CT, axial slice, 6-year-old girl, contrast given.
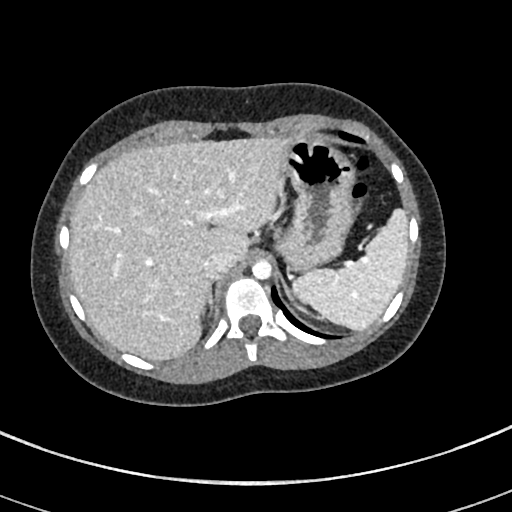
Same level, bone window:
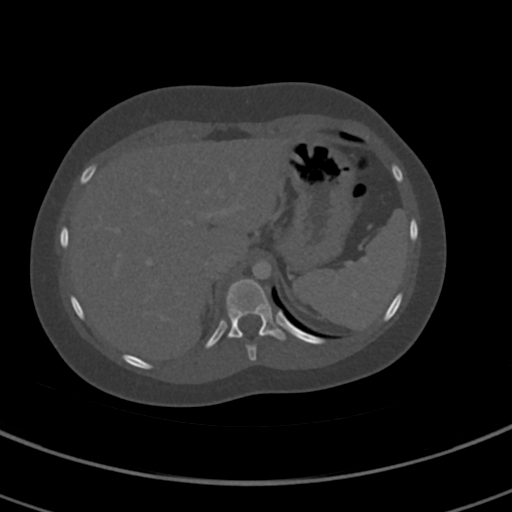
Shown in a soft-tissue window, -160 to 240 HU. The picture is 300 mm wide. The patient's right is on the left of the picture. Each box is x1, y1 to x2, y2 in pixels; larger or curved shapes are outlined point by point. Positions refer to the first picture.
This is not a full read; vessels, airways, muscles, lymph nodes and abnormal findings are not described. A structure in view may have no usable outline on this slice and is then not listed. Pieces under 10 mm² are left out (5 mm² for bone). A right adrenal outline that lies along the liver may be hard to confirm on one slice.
Structures:
Spinal canal: x1=238 y1=313 x2=261 y2=334. The left lung is at x1=273 y1=292 x2=281 y2=306; outline [286, 313, 289, 313, 308, 330, 300, 328, 295, 325, 287, 317]. The liver is at outline [250, 138, 292, 139, 283, 163, 278, 206, 263, 226, 247, 234, 248, 246, 243, 258, 207, 281, 199, 310, 201, 334, 198, 340, 182, 354, 167, 360, 145, 359, 118, 349, 86, 315, 71, 278, 70, 229, 83, 192, 105, 163, 134, 148]. Spleen: outline [396, 208, 406, 213, 405, 264, 390, 300, 367, 327, 352, 329, 340, 325, 296, 297, 293, 282, 300, 276, 317, 269, 339, 269, 361, 262, 366, 257, 368, 244]. Stomach at outline [308, 138, 329, 142, 350, 161, 354, 173, 349, 196, 353, 221, 336, 257, 297, 272, 289, 268, 284, 257, 273, 250, 272, 244, 293, 221, 297, 194, 286, 168, 288, 152, 295, 142]. The large intestine is at x1=351 y1=180 x2=369 y2=215; x1=354 y1=153 x2=370 y2=171. Right adrenal gland at x1=202 y1=284 x2=213 y2=319. Left adrenal gland at outline [274, 262, 277, 264, 284, 281, 291, 289, 293, 297, 302, 306, 314, 314, 324, 317, 323, 319, 316, 319, 306, 314, 289, 301, 273, 265]. Bones at x1=59 y1=227 x2=68 y2=248; x1=70 y1=296 x2=84 y2=319; x1=80 y1=165 x2=95 y2=183; x1=122 y1=354 x2=152 y2=369; x1=205 y1=320 x2=227 y2=348; outline [241, 278, 252, 279, 263, 290, 271, 308, 274, 323, 276, 322, 276, 314, 278, 311, 281, 311, 293, 326, 324, 341, 320, 344, 305, 342, 278, 324, 275, 325, 285, 335, 283, 340, 272, 335, 261, 336, 258, 334, 262, 325, 261, 318, 253, 313, 243, 315, 238, 320, 238, 327, 243, 334, 241, 337, 228, 337, 231, 322, 226, 305, 226, 296, 230, 286]; x1=246 y1=344 x2=256 y2=360; x1=383 y1=293 x2=402 y2=321; x1=391 y1=164 x2=402 y2=182; x1=409 y1=218 x2=417 y2=241. The skin surface is at outline [279, 82, 319, 84, 353, 96, 371, 108, 425, 168, 443, 217, 445, 267, 439, 295, 422, 330, 398, 358, 382, 369, 353, 381, 310, 391, 257, 393, 208, 405, 176, 407, 132, 401, 91, 384, 65, 361, 44, 330, 34, 305, 30, 281, 30, 254, 36, 219, 67, 152, 102, 114, 144, 92, 175, 86, 255, 86].